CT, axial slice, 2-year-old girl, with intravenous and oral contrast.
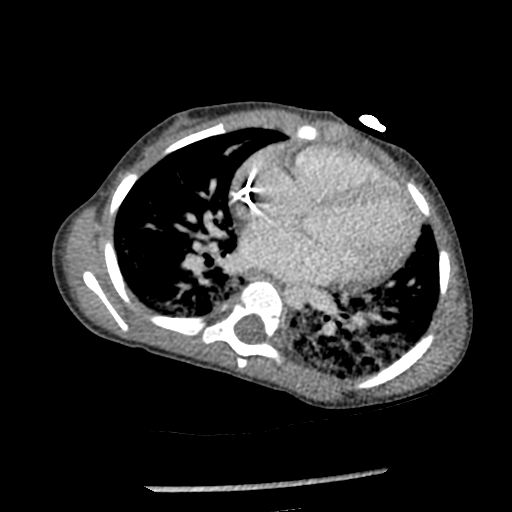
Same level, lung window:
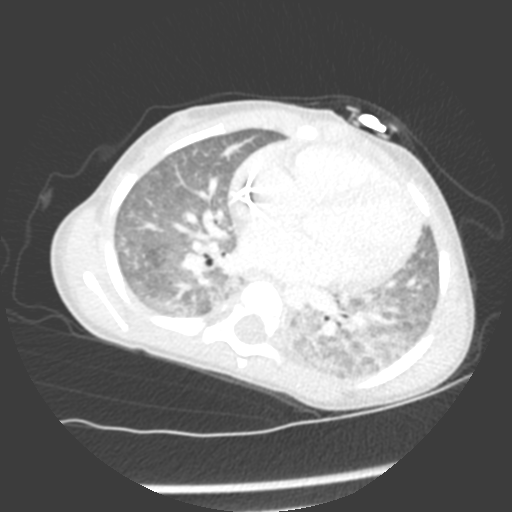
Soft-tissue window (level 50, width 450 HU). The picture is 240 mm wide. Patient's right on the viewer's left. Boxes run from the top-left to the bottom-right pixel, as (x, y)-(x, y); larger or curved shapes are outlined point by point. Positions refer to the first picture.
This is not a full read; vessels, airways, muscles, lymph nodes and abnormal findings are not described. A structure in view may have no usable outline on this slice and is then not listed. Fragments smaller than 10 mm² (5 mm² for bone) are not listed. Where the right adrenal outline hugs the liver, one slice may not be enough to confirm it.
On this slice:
[{"structure": "spinal canal", "location": ["outline (252, 315) (258, 316) (263, 323) (264, 337) (263, 340) (259, 343) (248, 343) (241, 340) (234, 330) (235, 325) (241, 319)"]},
{"structure": "right lung", "location": ["outline (244, 126) (277, 128) (286, 138) (249, 158) (233, 181) (230, 196) (236, 218) (237, 245) (223, 261) (231, 279) (230, 296) (201, 317) (161, 315) (150, 311) (128, 290) (118, 265) (112, 242) (112, 224) (118, 207) (140, 174) (162, 156)"]},
{"structure": "left lung", "location": ["outline (424, 224) (432, 228) (437, 242) (440, 290) (437, 309) (425, 334) (390, 363) (359, 377) (341, 379) (307, 364) (294, 348) (298, 337) (312, 324) (317, 324) (325, 334) (332, 334) (338, 323) (344, 320) (342, 308) (349, 299) (395, 270) (412, 249)"]},
{"structure": "heart", "location": ["outline (288, 141) (325, 144) (359, 154) (381, 168) (408, 195) (419, 213) (420, 224) (411, 250) (396, 269) (367, 285) (330, 287) (298, 283) (265, 265) (245, 260) (232, 217) (232, 183) (249, 157)"]},
{"structure": "esophagus", "location": ["outline (251, 266) (261, 268) (285, 280) (288, 283) (287, 287) (284, 290) (280, 291) (269, 280) (247, 279) (245, 276) (245, 272)"]},
{"structure": "skeleton", "location": ["outline (86, 271) (90, 272) (94, 276) (107, 300) (126, 324) (127, 328) (125, 330) (122, 329) (118, 324) (99, 296) (86, 285) (83, 279) (83, 274)", "outline (107, 244) (111, 246) (113, 250) (117, 266) (121, 275) (123, 288) (127, 296) (126, 301) (114, 287) (107, 270) (107, 266) (105, 263) (105, 246)", "(110, 175)-(135, 211)", "outline (156, 317) (194, 318) (197, 319) (203, 325) (196, 333) (189, 335) (158, 325) (153, 320)", "outline (219, 124) (223, 126) (223, 132) (203, 137) (170, 151) (167, 150) (173, 143) (178, 140)", "outline (262, 281) (269, 283) (274, 288) (281, 301) (281, 310) (277, 317) (279, 321) (276, 328) (271, 334) (267, 333) (261, 317) (256, 313) (249, 313) (242, 316) (233, 325) (233, 332) (245, 344) (265, 344) (270, 346) (276, 352) (277, 358) (260, 354) (239, 354) (223, 340) (206, 343) (203, 340) (204, 331) (225, 320) (236, 305) (244, 308) (246, 306) (242, 300) (244, 290) (250, 284)", "(238, 360)-(245, 366)", "(298, 126)-(316, 139)", "outline (428, 337) (431, 337) (431, 341) (425, 351) (406, 369) (391, 379) (379, 383) (377, 385) (369, 387) (360, 386) (364, 382) (376, 377) (383, 370) (399, 360) (423, 339)", "(408, 184)-(428, 213)", "(439, 252)-(450, 292)"]},
{"structure": "outer skin contour", "location": ["outline (244, 101) (273, 102) (329, 112) (368, 134) (390, 140) (415, 158) (429, 175) (451, 217) (463, 256) (472, 304) (471, 334) (465, 352) (456, 367) (435, 386) (402, 401) (325, 409) (231, 375) (108, 340) (87, 328) (70, 310) (58, 289) (52, 266) (54, 240) (63, 222) (153, 127) (185, 110)"]}]